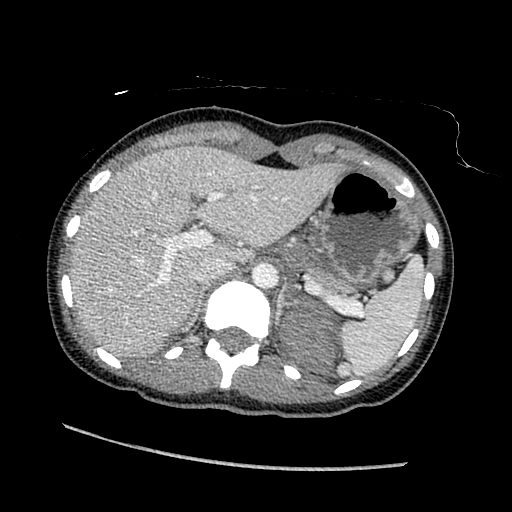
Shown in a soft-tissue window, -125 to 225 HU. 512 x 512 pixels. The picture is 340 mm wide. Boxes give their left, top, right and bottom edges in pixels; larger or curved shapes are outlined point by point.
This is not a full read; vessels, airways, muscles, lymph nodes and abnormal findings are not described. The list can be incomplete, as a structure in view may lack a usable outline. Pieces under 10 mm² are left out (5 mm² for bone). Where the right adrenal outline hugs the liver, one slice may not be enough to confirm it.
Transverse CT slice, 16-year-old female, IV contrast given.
Outlined structures:
[{"structure": "liver", "location": ["outline (188, 146) (215, 148) (280, 170) (302, 170) (325, 162) (345, 164) (352, 169) (342, 172) (315, 209) (290, 231) (260, 248) (250, 259) (201, 285) (186, 319) (155, 351) (140, 357) (114, 354) (89, 335) (76, 305) (70, 260) (81, 220) (116, 172) (155, 152)"]},
{"structure": "right adrenal gland", "location": ["outline (201, 287) (204, 287) (205, 289) (202, 296) (198, 315) (189, 329) (186, 332) (182, 332) (180, 330) (190, 317) (194, 309)"]},
{"structure": "spinal canal", "location": ["left=218, top=327, right=248, bottom=352"]},
{"structure": "left adrenal gland", "location": ["outline (284, 281) (286, 282) (282, 294) (284, 300) (286, 302) (294, 301) (297, 305) (285, 305) (282, 308) (279, 324) (275, 328) (276, 303)"]},
{"structure": "pancreas", "location": ["outline (310, 270) (324, 272) (336, 277) (351, 285) (354, 288) (354, 290) (351, 293) (339, 293) (331, 291) (313, 278) (309, 273)"]},
{"structure": "stomach", "location": ["outline (354, 170) (370, 174) (386, 185) (408, 206) (419, 224) (419, 234) (411, 248) (367, 284) (357, 284) (344, 278) (330, 261) (320, 237) (320, 219) (332, 188) (342, 176)"]},
{"structure": "spleen", "location": ["outline (416, 253) (420, 254) (423, 263) (423, 287) (419, 310) (410, 331) (389, 359) (375, 370) (363, 376) (341, 376) (337, 370) (339, 327) (349, 320) (362, 322) (368, 301) (390, 286) (382, 276) (392, 269) (397, 279) (402, 268)"]},
{"structure": "bones", "location": ["left=61, top=275, right=72, bottom=306", "left=66, top=216, right=80, bottom=236", "outline (105, 171) (109, 172) (108, 179) (99, 188) (90, 191) (89, 188) (92, 180) (99, 173)", "outline (98, 348) (101, 348) (111, 354) (118, 360) (120, 366) (117, 368) (105, 362) (98, 355)", "left=165, top=346, right=182, bottom=359", "outline (228, 282) (247, 284) (260, 292) (267, 300) (270, 313) (265, 336) (261, 338) (252, 336) (237, 326) (231, 325) (213, 329) (207, 325) (205, 316) (208, 300) (219, 287)", "outline (212, 338) (219, 344) (219, 348) (230, 357) (242, 352) (246, 348) (254, 344) (258, 345) (257, 361) (253, 365) (242, 364) (238, 366) (232, 374) (230, 384) (225, 388) (221, 387) (220, 385) (222, 380) (222, 369) (220, 365) (215, 359) (211, 358) (205, 352) (208, 342)", "left=284, top=365, right=300, bottom=379", "left=335, top=379, right=360, bottom=394", "left=396, top=178, right=413, bottom=197", "outline (415, 329) (418, 331) (417, 337) (405, 353) (398, 355) (398, 352) (401, 349) (406, 338)", "left=423, top=273, right=434, bottom=298", "left=425, top=223, right=438, bottom=247"]},
{"structure": "skin surface", "location": ["outline (198, 106) (231, 108) (280, 124) (328, 120) (355, 126) (397, 149) (427, 182) (449, 228) (453, 247) (453, 284) (447, 314) (431, 354) (415, 378) (397, 395) (378, 405) (360, 407) (332, 417) (271, 417) (238, 415) (217, 409) (176, 409) (108, 387) (86, 375) (66, 355) (54, 331) (46, 291) (48, 243) (65, 197) (94, 161) (124, 135) (164, 114)"]}]